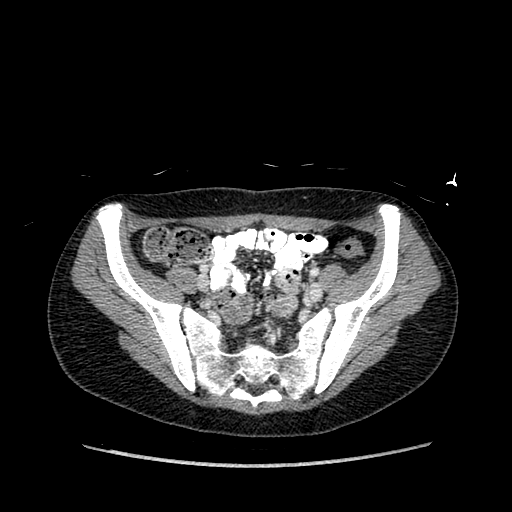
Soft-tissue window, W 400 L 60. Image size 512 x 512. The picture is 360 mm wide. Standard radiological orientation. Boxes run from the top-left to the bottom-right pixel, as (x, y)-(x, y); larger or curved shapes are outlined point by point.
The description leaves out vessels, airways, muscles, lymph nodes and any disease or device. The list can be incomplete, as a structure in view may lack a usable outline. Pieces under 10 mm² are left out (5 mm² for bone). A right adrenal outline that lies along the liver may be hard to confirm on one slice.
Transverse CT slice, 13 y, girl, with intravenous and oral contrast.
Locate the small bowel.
Outline (268, 227) (277, 228) (287, 234) (314, 233) (323, 236) (328, 242) (322, 251) (310, 256) (300, 269) (284, 268) (278, 271) (267, 286) (262, 285) (265, 270) (274, 265) (274, 255) (265, 249) (238, 246) (232, 262) (239, 270) (250, 275) (245, 291) (243, 293) (236, 291) (229, 284) (212, 290) (209, 277) (214, 256) (213, 239) (248, 228) (260, 230); area 20.1 cm².
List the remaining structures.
- Large bowel: (143, 225)-(211, 268); (210, 286)-(255, 324); (260, 269)-(301, 318); (336, 237)-(362, 258); area 26.7 cm²
- Bone: outline (116, 204) (121, 206) (118, 242) (127, 272) (150, 297) (181, 306) (179, 326) (184, 336) (187, 334) (184, 309) (190, 308) (215, 325) (220, 334) (217, 346) (221, 351) (230, 355) (251, 345) (283, 356) (298, 347) (297, 334) (303, 325) (327, 308) (331, 317) (320, 344) (313, 384) (295, 399) (275, 373) (259, 384) (250, 383) (242, 374) (235, 375) (233, 383) (221, 394) (212, 393) (195, 377) (195, 388) (189, 390) (174, 372) (150, 314) (117, 284) (109, 269) (104, 237) (96, 217) (104, 206); outline (236, 388) (243, 390) (253, 397) (259, 396) (269, 390) (276, 390) (282, 397) (276, 402) (264, 400) (260, 401) (255, 406) (253, 406) (249, 400) (233, 398) (230, 395) (231, 392); outline (384, 204) (395, 206) (400, 215) (398, 267) (394, 282) (386, 295) (367, 311) (333, 379) (323, 390) (316, 393) (325, 342) (336, 320) (334, 309) (339, 304) (361, 297) (379, 271) (385, 240) (384, 224) (379, 210)
- Body surface (skin): outline (302, 186) (368, 190) (398, 198) (419, 214) (447, 257) (457, 285) (455, 330) (442, 361) (422, 385) (377, 413) (329, 433) (284, 438) (236, 437) (193, 431) (148, 419) (91, 395) (66, 375) (50, 343) (46, 317) (48, 294) (56, 264) (69, 237) (96, 203) (115, 194) (157, 194) (204, 187) (271, 190)